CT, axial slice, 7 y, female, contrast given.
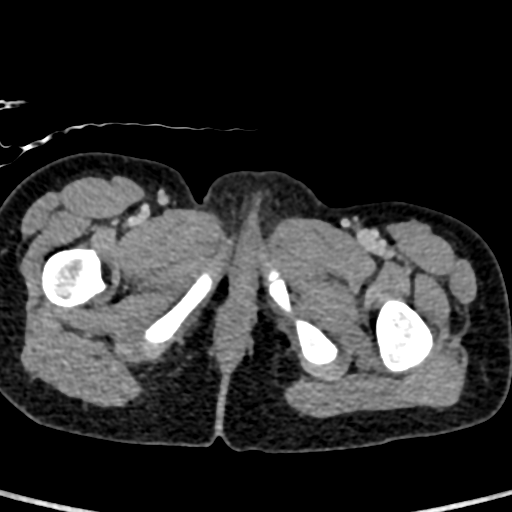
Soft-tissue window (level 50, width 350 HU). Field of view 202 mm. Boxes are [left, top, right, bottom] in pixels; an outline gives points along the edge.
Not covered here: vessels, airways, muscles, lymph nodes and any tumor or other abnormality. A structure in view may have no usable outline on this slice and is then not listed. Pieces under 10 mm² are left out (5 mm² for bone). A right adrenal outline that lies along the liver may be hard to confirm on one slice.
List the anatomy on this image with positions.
- Right proximal femur: outline 69,250 90,250 97,256 99,272 105,287 82,303 66,306 53,302 46,295 42,278 48,261 54,255
- Left proximal femur: outline 390,301 402,303 412,309 424,323 431,336 431,347 426,356 415,365 402,370 391,369 385,364 377,341 376,326 378,317 382,308
- Other bones: outline 204,274 206,274 211,280 209,289 186,315 171,336 161,342 154,343 148,340 146,338 146,331 176,306 198,279; [269, 271, 289, 310]; [297, 321, 336, 364]
- Skin surface: outline 80,152 113,152 164,164 182,176 199,201 217,178 229,172 273,170 300,180 328,206 391,200 431,208 463,222 485,241 510,282 510,287 507,287 511,309 511,388 507,397 510,401 482,423 447,435 361,449 291,455 238,451 221,439 193,449 114,443 65,433 29,419 2,401 0,394 1,196 47,162